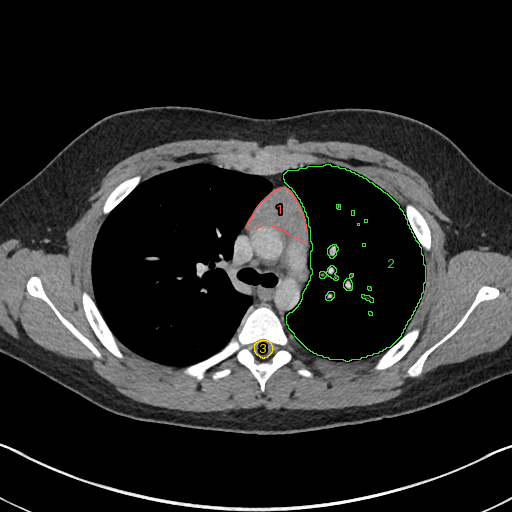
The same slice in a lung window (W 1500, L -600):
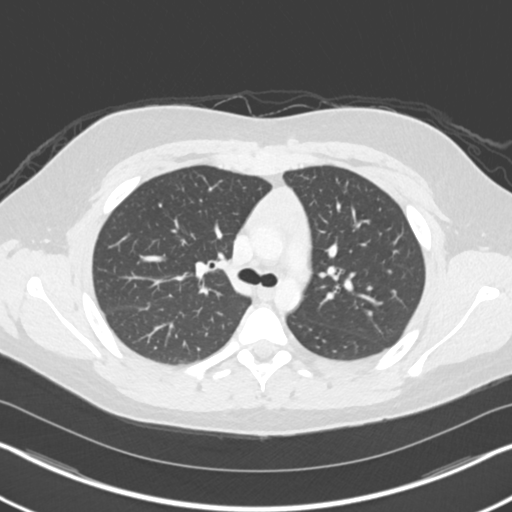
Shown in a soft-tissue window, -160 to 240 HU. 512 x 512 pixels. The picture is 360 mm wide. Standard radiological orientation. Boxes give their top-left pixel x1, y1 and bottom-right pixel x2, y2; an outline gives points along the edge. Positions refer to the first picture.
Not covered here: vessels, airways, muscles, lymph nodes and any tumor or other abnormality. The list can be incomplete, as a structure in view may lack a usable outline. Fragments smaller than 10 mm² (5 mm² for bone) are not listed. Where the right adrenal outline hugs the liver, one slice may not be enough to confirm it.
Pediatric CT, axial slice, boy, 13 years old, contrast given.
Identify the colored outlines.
1: thymus
2: left lung
3: spinal canal
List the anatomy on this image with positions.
Spinal canal: x1=254 y1=340 x2=273 y2=358
Right lung: outline [196, 164, 259, 176, 271, 188, 258, 201, 235, 236, 229, 259, 219, 253, 219, 259, 213, 262, 212, 267, 209, 261, 195, 263, 195, 274, 199, 278, 210, 270, 222, 270, 233, 288, 250, 298, 250, 305, 221, 348, 198, 361, 170, 365, 133, 351, 110, 328, 94, 292, 92, 255, 102, 225, 130, 193, 155, 176] with a hole [146, 255, 157, 255, 160, 259, 150, 262, 143, 259]; x1=238 y1=269 x2=257 y2=284
Left lung: outline [325, 164, 345, 168, 366, 178, 399, 205, 421, 247, 425, 265, 421, 298, 401, 336, 378, 353, 349, 361, 313, 353, 286, 324, 286, 315, 300, 302, 312, 273, 312, 244, 304, 208, 284, 182, 283, 174, 287, 170] with a hole [333, 244, 338, 249, 331, 258, 327, 249] with a hole [331, 265, 336, 269, 336, 280, 326, 273] with a hole [347, 278, 352, 283, 350, 290, 343, 286] with a hole [329, 291, 334, 296, 327, 300, 325, 296]
Thymus: outline [281, 187, 285, 187, 291, 192, 303, 212, 307, 230, 307, 243, 287, 234, 280, 228, 271, 225, 262, 225, 256, 229, 246, 228, 248, 221, 260, 202, 274, 190]
Esophagus: x1=257 y1=287 x2=274 y2=300
Skeleton: outline [32, 277, 36, 277, 39, 279, 44, 293, 53, 306, 92, 344, 99, 353, 98, 356, 61, 321, 54, 310, 46, 301, 40, 297, 33, 296, 29, 293, 27, 290, 27, 283]; outline [84, 294, 92, 301, 101, 316, 113, 338, 120, 356, 112, 353, 101, 342, 90, 325, 83, 306]; outline [133, 178, 139, 179, 135, 186, 111, 209, 106, 212, 104, 211, 105, 203, 111, 193, 122, 183]; outline [232, 343, 236, 343, 238, 347, 227, 356, 207, 367, 202, 372, 202, 376, 200, 378, 196, 375, 189, 373, 189, 368, 219, 354]; x1=214 y1=370 x2=229 y2=377; outline [243, 349, 246, 349, 252, 355, 253, 362, 256, 365, 270, 365, 273, 362, 274, 356, 281, 350, 287, 352, 290, 358, 287, 362, 278, 367, 266, 379, 264, 383, 264, 388, 262, 389, 260, 382, 251, 370, 238, 359, 238, 354]; x1=239 y1=308 x2=286 y2=344; x1=300 y1=370 x2=309 y2=375; outline [414, 331, 417, 332, 417, 336, 408, 350, 390, 366, 379, 369, 377, 367, 380, 361, 390, 349, 406, 335]; outline [409, 206, 420, 214, 427, 225, 430, 234, 429, 247, 426, 247, 420, 242, 410, 224, 407, 215, 407, 209]; outline [484, 286, 495, 288, 499, 293, 496, 297, 492, 299, 482, 300, 479, 302, 468, 314, 460, 327, 448, 338, 436, 346, 427, 355, 423, 362, 420, 372, 414, 375, 410, 374, 410, 368, 416, 363, 422, 355, 441, 341, 461, 321, 474, 302, 478, 292]
Outer skin contour: outline [155, 106, 200, 108, 249, 118, 285, 118, 323, 110, 365, 108, 406, 116, 443, 134, 482, 173, 511, 193, 511, 373, 447, 401, 403, 415, 312, 431, 260, 435, 183, 427, 119, 415, 1, 353, 1, 200, 30, 180, 95, 123, 119, 112]